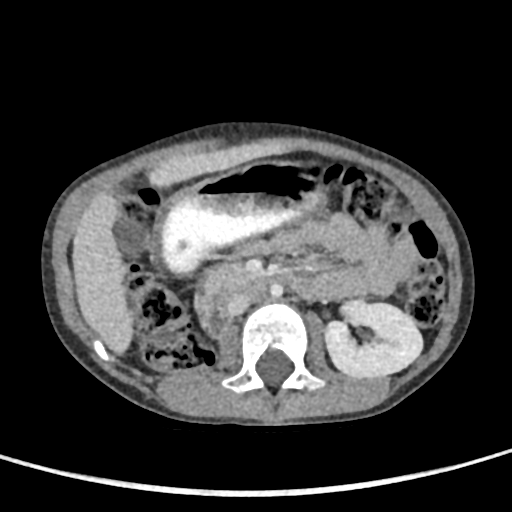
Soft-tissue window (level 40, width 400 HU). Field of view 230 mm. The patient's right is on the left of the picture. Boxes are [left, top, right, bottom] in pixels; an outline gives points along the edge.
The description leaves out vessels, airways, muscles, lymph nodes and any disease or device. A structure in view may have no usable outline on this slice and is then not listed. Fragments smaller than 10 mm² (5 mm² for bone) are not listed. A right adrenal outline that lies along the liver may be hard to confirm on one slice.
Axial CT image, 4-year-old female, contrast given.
On this slice:
Spinal canal: outline 269,350 277,350 282,352 289,358 292,363 292,370 289,375 283,381 276,385 270,384 264,380 256,369 257,361 265,352
Liver: outline 112,187 117,196 108,231 118,257 121,294 132,324 131,340 122,354 113,351 86,321 78,298 73,259 73,235 78,218 100,193; outline 260,141 282,142 290,144 292,148 289,151 262,155 241,163 186,177 170,184 158,184 148,178 149,170 153,166 174,156
Gallbladder: outline 121,216 125,216 137,221 148,231 150,240 148,245 142,252 134,255 126,255 121,253 116,246 111,235 110,229 112,222 116,218
Stomach: outline 274,160 297,162 316,179 322,192 319,208 300,220 216,249 190,273 172,270 165,263 158,243 160,217 167,201 176,193 219,174
Pancreas: outline 229,262 241,263 249,272 253,273 255,277 236,285 207,287 206,278 209,271 214,266
Duodenum: outline 276,275 282,275 284,277 283,283 271,283 256,295 252,296 243,293 235,295 230,300 227,309 230,322 221,336 213,339 206,334 200,320 198,308 200,294 204,287 208,290 228,289 248,284 263,276
Small intestine: outline 330,211 343,212 369,225 382,223 392,239 401,234 410,239 417,266 391,297 350,297 338,302 311,303 288,289 285,283 287,274 307,276 342,264 314,245 268,257 225,258 226,250 231,246
Large intestine: outline 144,185 155,186 163,192 164,198 161,206 154,210 144,210 139,208 133,214 120,212 117,209 117,204 122,192 128,187 137,187; outline 126,261 137,262 150,269 154,277 175,294 199,338 215,348 218,363 214,368 162,371 143,363 138,353 134,321 122,286 121,269; outline 315,161 344,162 375,174 397,189 399,205 420,215 429,225 437,239 447,284 446,310 433,329 421,327 406,308 408,283 419,267 418,253 411,237 403,231 392,237 384,222 368,222 353,212 344,211 338,190 324,187 306,166 308,162
Left kidney: outline 347,300 391,304 407,314 416,324 423,343 417,360 399,371 378,377 356,378 343,374 328,353 325,327 331,321 344,319 339,309
Bones: [94, 341, 107, 359]; outline 272,304 283,304 300,317 306,336 303,365 312,376 323,381 320,388 312,392 308,392 304,387 284,388 282,385 295,370 295,364 283,350 268,346 254,365 263,384 261,387 237,392 222,384 224,380 237,375 242,369 244,328 249,317 260,308
Skin surface: outline 224,121 270,121 308,126 374,147 423,175 455,212 473,261 474,292 469,323 459,345 443,366 393,407 361,419 309,425 246,427 177,421 142,408 108,387 82,366 58,337 44,299 41,248 48,217 63,191 87,170 123,152 188,128